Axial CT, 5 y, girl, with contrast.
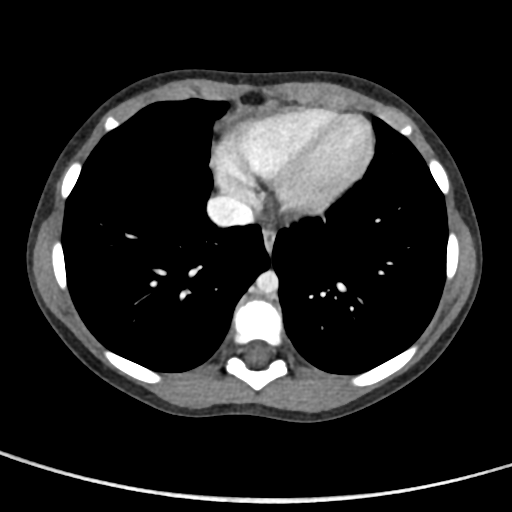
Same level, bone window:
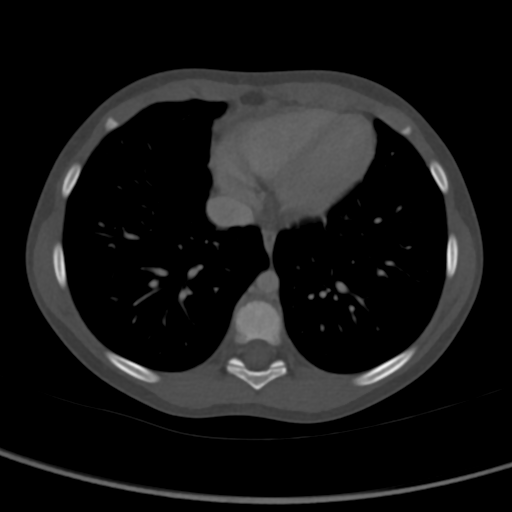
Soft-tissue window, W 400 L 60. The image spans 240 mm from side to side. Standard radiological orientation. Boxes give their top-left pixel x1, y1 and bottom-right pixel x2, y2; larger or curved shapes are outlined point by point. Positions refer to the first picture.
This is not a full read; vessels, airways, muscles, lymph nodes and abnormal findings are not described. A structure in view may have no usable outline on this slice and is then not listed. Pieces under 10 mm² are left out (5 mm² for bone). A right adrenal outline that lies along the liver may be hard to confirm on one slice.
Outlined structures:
- Right lung: outline [187, 100, 226, 104, 225, 110, 211, 124, 207, 161, 210, 187, 205, 200, 205, 215, 217, 230, 256, 226, 267, 255, 267, 267, 256, 275, 235, 302, 223, 338, 204, 361, 182, 371, 160, 371, 109, 349, 88, 328, 68, 286, 62, 233, 68, 197, 86, 161, 102, 139, 151, 104] with a hole [198, 263, 203, 267, 189, 280, 187, 271] with a hole [143, 267, 162, 267, 168, 274, 157, 276, 143, 270] with a hole [151, 279, 158, 281, 158, 290, 135, 306, 133, 303, 151, 290, 147, 284] with a hole [185, 286, 192, 293, 186, 297, 182, 307, 177, 294]; area 80.6 cm²
- Heart: outline [298, 106, 363, 116, 372, 131, 372, 154, 358, 177, 330, 200, 309, 212, 275, 219, 220, 189, 213, 170, 213, 153, 221, 138, 238, 123]; area 29.9 cm²
- Vertebral canal: outline [255, 340, 260, 340, 264, 342, 270, 351, 270, 357, 267, 363, 262, 367, 251, 366, 246, 361, 244, 355, 246, 346]
- Esophagus: x1=264 y1=229 x2=274 y2=250
- Left lung: outline [376, 119, 400, 134, 417, 151, 443, 196, 447, 225, 445, 278, 429, 322, 412, 343, 364, 371, 335, 373, 311, 363, 288, 335, 280, 302, 280, 278, 272, 262, 272, 253, 281, 230, 298, 226, 304, 220, 320, 220, 325, 225, 328, 211, 363, 180, 376, 153] with a hole [337, 281, 348, 287, 345, 294, 335, 289]; area 61.2 cm²
- Bone: x1=52 y1=243 x2=65 y2=287; x1=61 y1=164 x2=80 y2=197; x1=105 y1=117 x2=117 y2=129; outline [107, 352, 133, 362, 149, 370, 157, 375, 159, 379, 151, 383, 140, 380, 127, 374, 116, 367, 108, 359, 106, 356]; outline [231, 358, 237, 358, 244, 364, 247, 369, 252, 371, 266, 370, 273, 362, 281, 360, 285, 365, 286, 372, 283, 375, 269, 381, 257, 390, 228, 371, 226, 367, 228, 361]; outline [254, 300, 270, 304, 278, 313, 280, 318, 280, 330, 279, 341, 277, 343, 272, 344, 259, 338, 251, 339, 245, 342, 237, 341, 236, 337, 238, 332, 235, 323, 236, 313, 242, 306]; outline [412, 348, 415, 349, 412, 356, 399, 369, 393, 373, 372, 384, 357, 385, 354, 383, 353, 381, 355, 378]; x1=401 y1=126 x2=411 y2=134; x1=430 y1=161 x2=448 y2=192; x1=447 y1=234 x2=458 y2=277
- Body surface (skin): outline [186, 69, 232, 72, 321, 70, 354, 75, 382, 86, 405, 101, 443, 143, 459, 171, 473, 207, 481, 240, 482, 267, 475, 297, 457, 332, 437, 359, 409, 383, 362, 409, 323, 421, 284, 421, 250, 415, 177, 415, 148, 405, 108, 383, 86, 366, 53, 329, 32, 291, 26, 251, 36, 207, 57, 159, 86, 120, 117, 92, 149, 76]